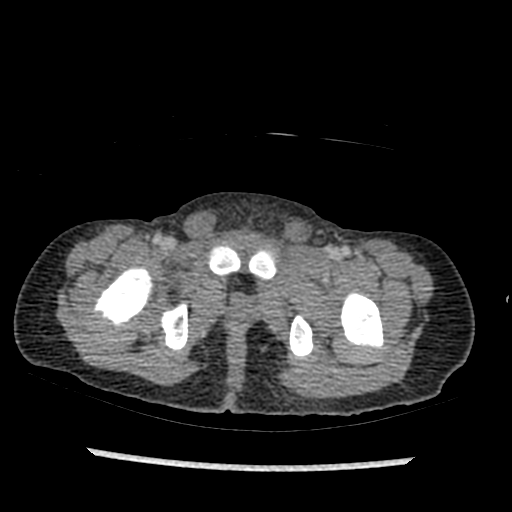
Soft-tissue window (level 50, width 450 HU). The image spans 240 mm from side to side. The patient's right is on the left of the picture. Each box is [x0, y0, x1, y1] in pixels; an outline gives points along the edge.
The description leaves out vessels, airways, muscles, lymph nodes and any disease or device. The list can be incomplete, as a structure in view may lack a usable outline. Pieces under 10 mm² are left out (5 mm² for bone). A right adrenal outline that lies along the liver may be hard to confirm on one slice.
Axial CT, male aged 2, IV and oral contrast given.
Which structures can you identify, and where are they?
Right proximal femur: [98, 267, 152, 322]. Rectum: [225, 314, 252, 332]. Prostate at [229, 291, 257, 313]. The left proximal femur is at [341, 293, 383, 345]. Other bones: [161, 304, 188, 349]; [210, 246, 240, 274]; [249, 251, 275, 278]; [289, 316, 313, 356]. The outer skin contour is at outline 219,192 277,196 297,202 341,226 405,232 434,243 455,266 471,301 474,335 464,361 441,389 424,401 352,416 296,417 173,409 100,390 67,374 40,367 25,357 14,333 16,302 31,267 57,236 74,226 96,220 160,216 198,197.